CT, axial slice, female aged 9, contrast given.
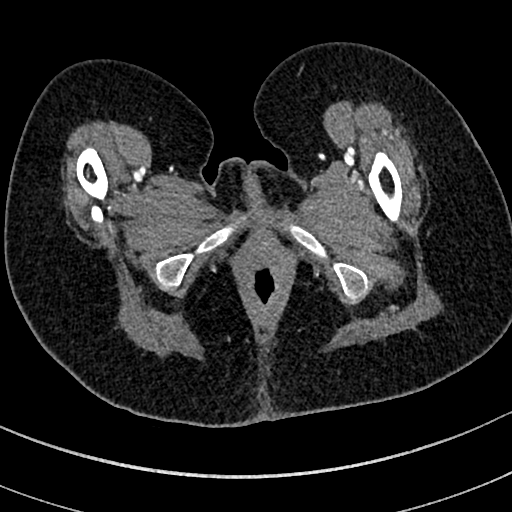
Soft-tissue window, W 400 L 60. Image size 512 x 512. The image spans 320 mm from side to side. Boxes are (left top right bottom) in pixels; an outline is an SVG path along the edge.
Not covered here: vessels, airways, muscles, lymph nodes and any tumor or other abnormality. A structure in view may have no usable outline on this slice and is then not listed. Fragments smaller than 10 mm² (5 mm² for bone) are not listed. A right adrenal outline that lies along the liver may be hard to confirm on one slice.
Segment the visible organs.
Right proximal femur: (76 148 108 199); (91 205 103 222). The rectum is at (250 263 278 309). The left proximal femur is at (369 152 402 221). Other bones at (156 254 192 285); outline M224 228L231 229L226 238L222 242L205 251H197L200 245L205 242L209 237Z; outline M293 226L298 227L310 234L322 247L325 254L322 256L299 241L293 235Z; (334 263 367 300). The skin surface is at outline M333 41L366 44L401 58L427 78L467 124L510 205V329L475 361L431 387L404 397L358 407L239 428H209L146 419L107 403L68 372L34 336L14 299L1 256V217L12 163L36 100L47 84L72 64L95 58L122 60L159 75L202 112L212 133V168L231 158L278 162L279 153L256 123V95L267 76L287 57L308 46Z.